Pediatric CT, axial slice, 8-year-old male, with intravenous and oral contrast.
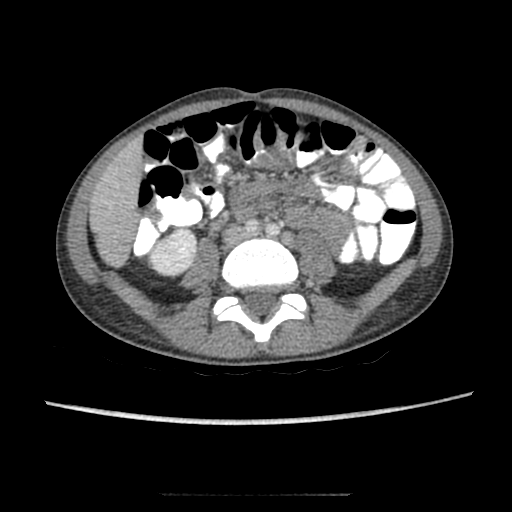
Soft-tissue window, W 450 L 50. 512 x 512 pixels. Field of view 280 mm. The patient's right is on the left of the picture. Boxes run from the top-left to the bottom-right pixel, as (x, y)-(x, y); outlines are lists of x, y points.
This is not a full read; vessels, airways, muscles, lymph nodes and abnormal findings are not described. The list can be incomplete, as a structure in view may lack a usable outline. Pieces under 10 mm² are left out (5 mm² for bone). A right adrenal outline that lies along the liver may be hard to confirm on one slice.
On this slice:
Liver: outline (136, 137) (141, 141) (136, 228) (126, 259) (115, 268) (102, 259) (96, 246) (90, 223) (90, 204) (95, 187) (105, 169)
Large intestine: outline (245, 101) (287, 108) (351, 126) (355, 133) (344, 149) (320, 159) (303, 173) (273, 175) (224, 188) (215, 195) (199, 221) (168, 228) (143, 255) (137, 256) (135, 242) (144, 178) (145, 132) (178, 118); (379, 210)-(417, 265)
Right kidney: (147, 229)-(197, 276)
Small intestine: outline (361, 134) (389, 155) (415, 199) (412, 208) (387, 207) (383, 211) (374, 261) (338, 261) (317, 232) (289, 226) (284, 219) (284, 211) (299, 200) (290, 194) (269, 196) (264, 209) (246, 219) (238, 219) (228, 206) (227, 194) (234, 187) (266, 180) (309, 177) (318, 164) (347, 151)
Bones: outline (286, 294) (299, 294) (302, 296) (306, 304) (306, 307) (302, 312) (304, 316) (300, 319) (290, 318) (280, 322) (273, 328) (266, 341) (257, 341) (254, 334) (241, 323) (233, 320) (219, 320) (217, 315) (213, 312) (213, 308) (219, 299) (231, 296) (237, 298) (238, 301) (236, 304) (241, 307) (242, 311) (253, 322) (264, 324) (267, 323) (279, 310) (283, 303) (281, 298); outline (262, 238) (278, 242) (290, 253) (297, 266) (296, 278) (291, 282) (272, 284) (243, 286) (230, 284) (222, 275) (226, 258) (241, 243)
Skin surface: outline (211, 88) (230, 88) (245, 93) (290, 88) (324, 96) (374, 123) (417, 160) (445, 203) (453, 240) (451, 264) (445, 282) (420, 315) (377, 341) (333, 357) (309, 362) (231, 367) (199, 364) (141, 349) (106, 333) (80, 312) (63, 285) (56, 258) (58, 220) (72, 185) (94, 155) (118, 133) (178, 98)